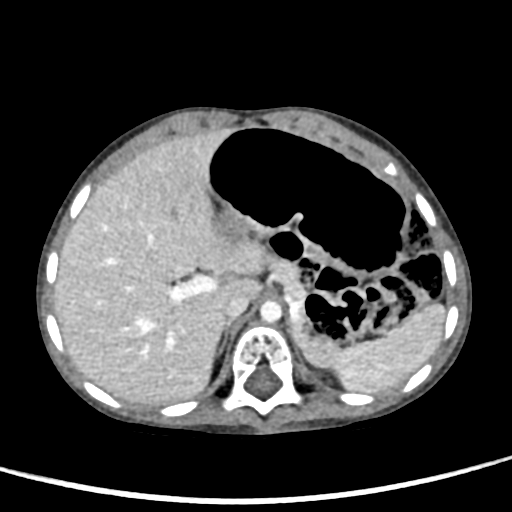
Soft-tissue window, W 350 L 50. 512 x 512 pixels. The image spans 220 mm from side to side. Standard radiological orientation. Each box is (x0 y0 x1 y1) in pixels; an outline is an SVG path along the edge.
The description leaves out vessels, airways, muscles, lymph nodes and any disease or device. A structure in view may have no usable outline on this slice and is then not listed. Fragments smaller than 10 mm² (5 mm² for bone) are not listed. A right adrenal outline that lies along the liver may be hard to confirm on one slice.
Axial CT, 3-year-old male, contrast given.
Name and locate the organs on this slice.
Spinal canal: (249 371 275 396)
Liver: outline M221 129L226 131L211 147L204 163V184L214 206L211 228L221 240L241 242L247 237L265 249L267 261L259 277V290L252 298L235 294L228 301L225 309L228 319L211 359L209 380L200 392L169 404L146 405L126 401L84 375L64 343L55 304L64 242L96 190L135 156L163 142Z
Spleen: outline M433 304H441L444 309L441 338L433 354L416 371L397 385L378 391L357 392L342 386L334 369V360L340 350L383 338L416 312Z
Stomach: outline M251 125L285 128L331 144L359 158L397 187L408 204L404 253L400 260L376 276H365L331 259L291 227L266 231L220 204L206 182L209 155L225 135Z
Pancreas: outline M270 258L280 260L294 270L296 280L302 290V313L307 326L318 337L336 347L332 361L328 367L318 368L314 366L308 360L296 340L294 335V327L297 318L296 303L283 279L270 268Z
Duodenum: (213 211 250 240)
Large intestine: outline M412 206L425 218L439 252L444 278L441 299L420 306L383 333H372L349 342L335 341L317 333L304 312V289L296 269L266 247V238L289 229L338 266L358 276L374 279L393 269L404 258Z
Right adrenal gland: (217 322 229 356)
Skeleton: (47 253 58 282); (47 316 62 350); (71 186 89 217); (84 382 119 407); (162 402 196 416); outline M255 327L270 328L285 341L291 355L292 386L299 397L297 402L279 403L263 414L250 405H241L231 409L224 406L234 389L236 376L233 364L237 346L244 334Z with a hole M256 364H268L283 381V386L265 402L248 394L242 387Z; (341 393 372 405); (404 365 430 391); (416 194 435 225); (444 251 456 284); (445 307 457 337)
Outer skin contour: outline M200 106L239 110L308 107L332 112L381 135L420 173L461 244L472 291L471 316L461 349L443 376L426 392L387 415L344 427L276 438L226 439L114 419L83 400L63 379L44 345L36 307L40 255L62 202L87 165L116 138L165 112Z